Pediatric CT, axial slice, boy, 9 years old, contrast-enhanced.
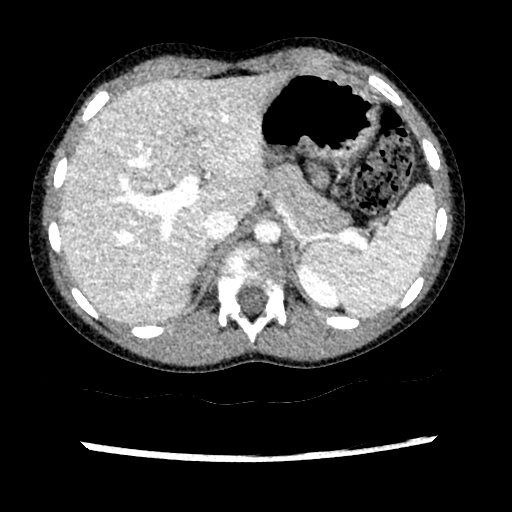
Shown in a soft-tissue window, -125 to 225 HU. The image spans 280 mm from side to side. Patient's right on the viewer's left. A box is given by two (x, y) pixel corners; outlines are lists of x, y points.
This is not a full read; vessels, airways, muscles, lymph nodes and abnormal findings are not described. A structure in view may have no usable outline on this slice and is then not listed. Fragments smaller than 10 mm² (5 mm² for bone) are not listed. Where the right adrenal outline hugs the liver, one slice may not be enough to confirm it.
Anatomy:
Liver at outline (285, 70) (291, 71) (266, 98) (256, 119) (256, 141) (263, 165) (259, 194) (226, 237) (206, 241) (203, 258) (189, 286) (186, 309) (178, 316) (158, 323) (119, 322) (97, 309) (68, 269) (59, 229) (59, 211) (68, 168) (97, 113) (116, 95) (144, 81) (219, 79); area 114.8 cm². The right adrenal is at outline (208, 241) (215, 242) (215, 244) (212, 247) (213, 256) (201, 284) (198, 285) (195, 283) (195, 280) (207, 254); area 1.1 cm². Vertebral canal at outline (248, 285) (258, 286) (262, 288) (266, 293) (266, 303) (264, 307) (258, 312) (252, 313) (245, 311) (240, 307) (236, 301) (237, 291) (241, 287). The stomach is at outline (300, 70) (343, 76) (375, 96) (375, 124) (354, 161) (333, 165) (295, 154) (266, 167) (258, 139) (260, 113) (277, 88); area 27.2 cm². Pancreas: outline (287, 162) (299, 170) (319, 196) (345, 210) (353, 219) (353, 226) (346, 229) (324, 230) (300, 235) (277, 205) (266, 184) (266, 178) (272, 170); area 10.1 cm². Left adrenal: (288, 237)-(298, 268). The left kidney is at outline (300, 264) (321, 276) (334, 288) (339, 298) (339, 305) (337, 307) (324, 307) (314, 301) (307, 294) (302, 287) (296, 272) (296, 269); area 3.2 cm². Spleen: outline (417, 183) (428, 184) (436, 200) (433, 232) (425, 262) (406, 291) (386, 311) (368, 319) (346, 315) (336, 288) (301, 260) (303, 251) (319, 241) (363, 250); area 26.7 cm². Small bowel at outline (307, 158) (323, 164) (329, 170) (331, 174) (331, 183) (325, 190) (319, 190) (315, 188) (307, 178) (302, 164) (303, 161); area 2.0 cm². The large bowel is at outline (383, 101) (391, 104) (400, 113) (409, 128) (414, 147) (414, 167) (405, 190) (393, 208) (381, 215) (367, 215) (354, 205) (350, 194) (350, 181) (354, 168) (375, 131) (380, 104); area 14.7 cm². Bone at (48, 223)-(60, 249); (54, 160)-(67, 186); (72, 289)-(96, 316); outline (100, 92) (105, 92) (107, 94) (107, 100) (90, 118) (84, 119) (83, 115) (85, 109) (96, 95); (133, 326)-(162, 337); outline (238, 252) (245, 255) (243, 259) (243, 268) (246, 272) (251, 274) (242, 281) (234, 295) (239, 306) (238, 314) (240, 317) (251, 324) (263, 318) (266, 315) (266, 305) (272, 285) (278, 286) (283, 295) (282, 302) (285, 320) (282, 323) (276, 317) (271, 317) (252, 339) (231, 315) (226, 317) (225, 323) (222, 324) (219, 321) (221, 302) (218, 284) (222, 278) (230, 278) (234, 274) (230, 270) (228, 262); (328, 316)-(357, 329); outline (372, 76) (386, 83) (397, 94) (400, 99) (400, 103) (397, 104) (393, 102) (375, 88) (369, 81); (401, 278)-(422, 306); (423, 140)-(439, 168); (436, 209)-(446, 237). The body surface (skin) is at outline (296, 37) (334, 40) (373, 56) (416, 96) (445, 136) (461, 179) (465, 217) (455, 262) (437, 297) (415, 322) (391, 339) (356, 357) (321, 367) (246, 363) (216, 371) (181, 373) (128, 361) (90, 342) (66, 321) (45, 292) (34, 268) (28, 235) (36, 170) (80, 93) (111, 63) (149, 45) (178, 42) (217, 50) (240, 50).